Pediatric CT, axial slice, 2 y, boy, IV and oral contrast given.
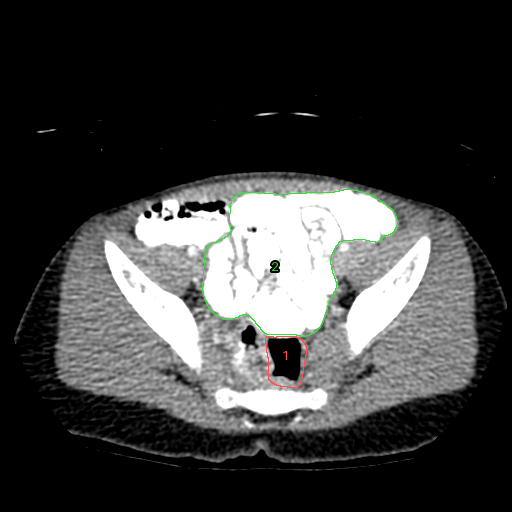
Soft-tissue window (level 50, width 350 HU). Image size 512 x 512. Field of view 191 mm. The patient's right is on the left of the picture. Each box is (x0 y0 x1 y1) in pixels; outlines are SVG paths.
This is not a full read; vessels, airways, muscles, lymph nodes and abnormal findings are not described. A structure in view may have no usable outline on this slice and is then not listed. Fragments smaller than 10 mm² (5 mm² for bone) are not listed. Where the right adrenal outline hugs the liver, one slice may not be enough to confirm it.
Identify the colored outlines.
1: rectum
2: small intestine
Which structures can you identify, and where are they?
| Label | Position |
|---|---|
| Large intestine | outline M215 196H222L227 200L229 230L225 235L202 248L194 244L147 245L136 237V216L150 203L164 198L208 199Z; (231 318 266 381) |
| Small intestine | outline M343 189L358 190L379 199L393 210L397 225L392 233L377 242L354 239L338 243L330 259L336 288L316 331L306 336L266 334L247 314L223 319L209 309L202 292L204 253L209 244L230 232L232 197L242 192L286 194Z |
| Rectum | (265 336 306 387) |
| Bones | outline M106 241L115 244L151 281L184 303L198 331L197 345L201 359L199 368L191 367L185 362L127 300L112 275L105 253Z; (215 388 326 415); outline M424 236L429 240V255L417 287L397 315L358 353H354L350 348L345 324L355 299L383 277Z |
| Skin surface | outline M247 171L332 175L422 200L457 218L482 248L504 291L505 313L477 383L451 420L424 445L386 457L322 464H288L262 458L226 462L173 459L117 447L74 432L60 420L39 391L20 353L18 326L42 272L75 229L98 212L172 186L203 177Z |